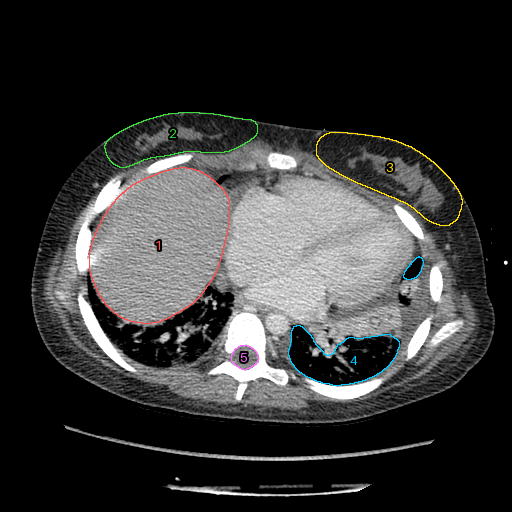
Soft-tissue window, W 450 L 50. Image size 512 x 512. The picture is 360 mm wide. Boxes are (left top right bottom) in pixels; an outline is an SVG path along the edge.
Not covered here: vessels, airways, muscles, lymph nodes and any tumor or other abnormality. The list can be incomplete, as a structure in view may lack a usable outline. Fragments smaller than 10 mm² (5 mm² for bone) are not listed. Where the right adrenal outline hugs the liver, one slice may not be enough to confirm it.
Axial CT, girl aged 12, with intravenous and oral contrast.
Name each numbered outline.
1: liver
2: right breast
3: left breast
4: left lung
5: spinal canal
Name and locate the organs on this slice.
Liver: outline M179 167L208 175L228 197V229L219 265L201 295L179 312L151 323L124 319L105 304L94 285L89 270L92 239L108 208L128 187L159 172Z. The right lung is at outline M209 286L227 292L232 297L224 323L202 354L191 361L166 367L147 365L127 355L103 329L91 301L93 294L124 324L143 328L168 324L183 339L193 330L185 319L184 312L205 298V290Z; (219 177 224 182). Right breast: outline M178 112L213 113L251 119L257 124V133L244 144L224 152L184 151L151 157L126 167L113 164L107 157L104 145L114 134L143 120Z. Heart: outline M283 178H305L333 184L399 218L409 231L412 243L409 261L401 273L367 301L324 319L292 315L262 305L244 294L232 280L225 261L235 207L253 187Z. Spinal canal at (231 345 258 369). Esophagus: (235 295 248 305). Left lung: outline M296 325L302 326L327 355L348 337L362 338L390 334L399 341V347L390 364L372 377L341 385L322 383L299 372L290 361L288 355L290 335L293 326Z; (403 256 423 279). Left breast at outline M329 132L389 138L425 155L458 189L462 204L457 219L449 225L433 223L406 203L326 166L316 155V144Z. The bones are at (75 224 91 271); outline M80 294L89 305L101 330L109 342L122 359L135 371L126 369L114 361L94 339L85 324L80 311L78 302V297Z; outline M112 180L119 181L118 188L120 190L122 189V191L109 205L101 211L94 213L91 210V208L94 206L99 193Z; outline M181 155H189L190 158L182 163L173 165L156 172L149 173L147 171V169L152 164L159 160Z; outline M242 312L255 316L262 326L266 339L264 350L266 364L271 368L283 370L288 377L284 385L265 377L248 380L244 383L246 387L241 398L237 399L235 395L241 383L225 373L210 372L225 361L243 370L253 367L258 362V353L247 344L238 346L230 353L225 349L229 323L235 314Z; (268 154 295 168); outline M374 379L381 380L375 388L363 395L349 399L332 398L321 394L312 389L311 384L307 381L311 380L331 386H349L364 383Z; outline M396 205L405 210L416 221L422 231V239L412 233L398 216L394 208Z; outline M428 318L430 319L428 334L419 349L414 355L409 358L407 356L408 344L420 324Z; (429 266 442 301); outline M451 322L461 323H458L455 326L457 329L456 330L437 343L433 344L431 341L436 333L443 326Z. Skin surface: outline M178 112H208L295 128L371 134L405 144L432 160L463 197L481 243L485 283L494 316L491 340L481 358L455 384L430 397L360 421L338 425L305 424L302 427L151 407L105 391L68 370L44 343L32 308L34 263L52 205L75 168L106 139L142 120Z.